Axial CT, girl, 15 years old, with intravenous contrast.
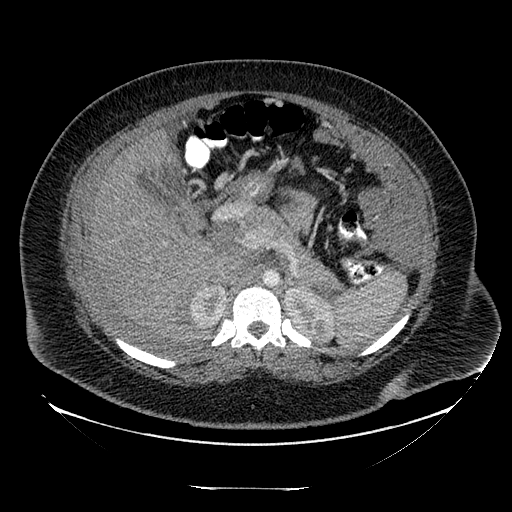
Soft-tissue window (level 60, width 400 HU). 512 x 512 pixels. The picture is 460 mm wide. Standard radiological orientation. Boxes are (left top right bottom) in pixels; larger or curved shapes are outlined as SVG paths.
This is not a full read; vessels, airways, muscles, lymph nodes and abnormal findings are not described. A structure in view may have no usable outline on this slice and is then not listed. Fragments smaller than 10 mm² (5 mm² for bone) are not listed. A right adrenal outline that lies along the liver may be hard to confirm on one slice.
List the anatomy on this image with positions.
[{"structure": "liver", "location": ["outline M160 129L168 137V164L163 183L159 186L141 174L139 185L199 239L244 259L243 270L235 278L205 283L189 297L185 312L192 326L198 331H210L202 341L167 339L126 317L105 291L91 251V208L105 171L129 146Z"]},
{"structure": "large bowel", "location": ["outline M249 99L262 100L274 106L296 102L305 108L307 121L296 132L279 139L264 138L261 141H253L248 137L230 138L226 146L210 150L206 165L202 169L186 167L182 161V150L193 126L200 121L218 117L231 102Z", "outline M348 206H353L357 209L360 224L369 239L361 242H351L346 247V251L367 259H379L387 264V267L382 272L361 284L349 283L346 271L339 265L340 252L336 225L339 216Z"]},
{"structure": "right kidney", "location": ["outline M211 284H217L224 288L226 294L225 308L222 316L216 324L205 329H199L195 326L191 319L189 313V305L191 300L203 288Z"]},
{"structure": "duodenum", "location": ["outline M230 195L241 197L257 204L242 213L246 228L241 238L237 235L233 238L237 245L245 246L257 251L259 255L255 260H251L235 251L218 247L212 244L207 236V230L211 225V215L213 211Z"]},
{"structure": "stomach", "location": ["outline M257 172L267 173L272 178L270 188L261 199L255 202L241 195L232 193V186L237 180Z"]},
{"structure": "pancreas", "location": ["outline M261 205L271 207L287 223L306 247L328 267L345 288L317 291L306 285L299 276L297 257L291 246L286 241H278L269 237L258 226L247 223L244 214Z"]},
{"structure": "vertebral canal", "location": ["outline M253 321H261L266 323L267 329L262 336H254L248 330L249 325Z"]},
{"structure": "small bowel", "location": ["outline M278 185L293 186L302 190H307L315 193L319 197V203L314 214L311 228L306 234L298 233L274 206V201L277 197Z"]},
{"structure": "left kidney", "location": ["outline M289 288L316 294L330 305L334 315V325L329 343L326 345H319L296 329L287 313L283 301L284 295Z"]},
{"structure": "spleen", "location": ["outline M391 270H397L406 277L407 292L403 301L375 334L357 345L343 347L335 338V298L347 290L361 288Z"]},
{"structure": "bone", "location": ["outline M117 340H121L133 347L152 354L161 359H166L174 362V365L171 367H161L141 361L129 355L122 349L118 344Z", "outline M252 287L262 288L275 296L280 305V319L282 321L288 319L292 327L310 341L309 347L300 346L284 333L282 334L285 342L283 347L270 341L259 349L249 342L239 347H233L231 337L218 345H212L223 322L225 320L231 321L234 318L233 306L237 296L243 290Z with a hole M261 319L268 325V330L257 339L246 328L253 321Z", "outline M407 315L408 317L403 327L387 343L375 351L363 355L362 354L368 347Z"]},
{"structure": "body surface (skin)", "location": ["outline M239 58L311 62L355 74L402 99L434 131L470 193L476 219L475 268L500 318V331L492 354L477 375L391 401L366 415L330 425L279 430L207 429L152 419L118 407L58 376L36 358L26 335L19 233L33 181L60 134L90 103L130 80L171 66Z"]}]